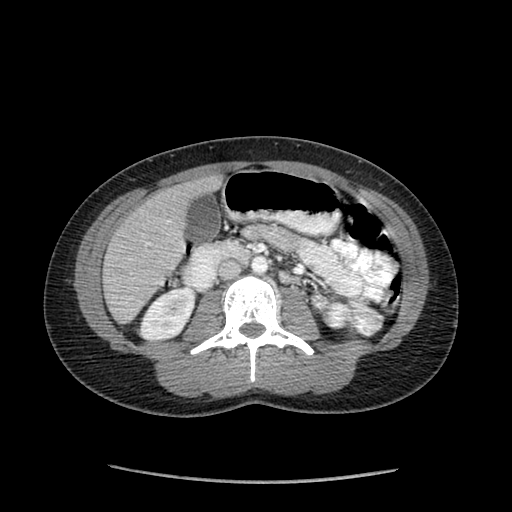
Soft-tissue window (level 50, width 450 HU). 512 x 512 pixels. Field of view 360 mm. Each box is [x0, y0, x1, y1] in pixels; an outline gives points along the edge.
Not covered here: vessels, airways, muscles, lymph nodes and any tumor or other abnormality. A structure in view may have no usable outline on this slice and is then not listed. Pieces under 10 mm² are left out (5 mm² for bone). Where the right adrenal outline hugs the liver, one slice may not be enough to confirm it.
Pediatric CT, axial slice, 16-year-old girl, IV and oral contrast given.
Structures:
Liver: outline 214,174 222,174 219,186 193,194 185,204 181,220 184,247 178,262 135,316 123,325 118,323 106,303 102,281 104,259 114,233 131,212 156,194 182,182
Gallbladder: outline 201,193 210,193 214,196 219,209 220,222 216,235 210,241 205,243 194,243 186,236 184,218 186,208 191,199
Stomach: outline 264,168 318,178 334,185 343,203 337,230 325,237 311,237 264,219 242,222 228,219 220,201 226,178 239,170
Duodenum: outline 220,241 233,242 247,249 251,255 248,266 243,266 233,258 225,258 217,266 215,282 211,287 200,290 185,283 181,275 192,253 201,246
Small intestine: outline 254,223 276,225 322,244 336,239 395,261 398,266 380,301 367,302 384,318 379,328 363,337 347,326 347,302 315,272 285,251 266,242 245,239 239,234 243,227; [278, 270, 299, 283]; outline 313,295 324,297 329,302 325,311 319,312 314,308 311,299
Large intestine: outline 187,241 191,242 193,244 193,247 179,272 179,284 169,289 162,289 161,288 164,283 182,261 185,253 184,246 185,242; outline 346,198 358,200 376,215 387,230 395,246 399,261 384,251 364,247 346,241 340,237 340,230 346,212 344,201; outline 397,272 400,272 402,276 402,286 399,300 396,308 391,313 385,314 381,310 380,304
Right kidney: outline 182,287 190,288 195,295 192,311 182,329 176,335 166,340 147,341 143,339 139,331 140,323 150,304 162,294
Left kidney: outline 335,302 342,303 345,309 345,321 339,327 331,326 327,320 328,309 330,305
Skeleton: outline 248,277 275,288 280,301 279,325 301,337 312,350 308,355 291,344 282,347 272,343 261,345 255,355 253,380 250,379 250,354 245,343 234,347 210,347 198,353 191,352 193,348 223,329 226,321 224,294 235,282 with a hole 252,320 262,324 265,330 255,338 248,338 239,331 239,328
Outer skin contour: outline 239,136 284,136 339,148 392,175 427,210 441,232 453,262 458,312 455,336 447,357 438,371 415,392 388,405 352,413 304,413 253,404 212,415 170,417 136,411 109,401 83,385 64,366 46,329 44,287 52,253 74,212 102,183 140,160 197,142